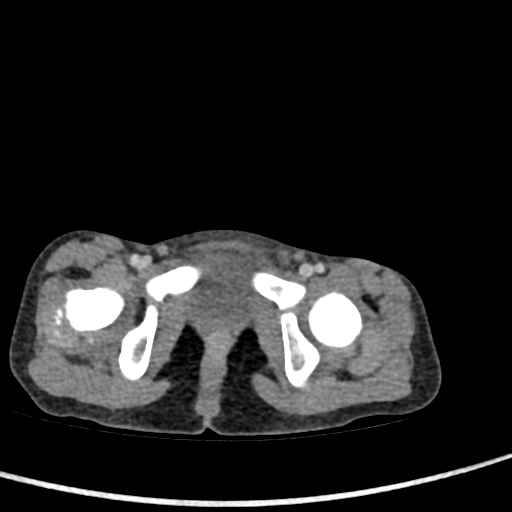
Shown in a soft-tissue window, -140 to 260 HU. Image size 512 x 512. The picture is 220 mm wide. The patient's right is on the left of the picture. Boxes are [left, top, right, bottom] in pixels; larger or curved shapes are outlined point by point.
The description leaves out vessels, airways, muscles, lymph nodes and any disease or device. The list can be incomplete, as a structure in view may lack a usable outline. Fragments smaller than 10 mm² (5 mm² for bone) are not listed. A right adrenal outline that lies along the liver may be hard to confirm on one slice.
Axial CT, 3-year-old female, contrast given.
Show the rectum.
At [207, 331, 230, 356].
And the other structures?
Right proximal femur: [55, 310, 61, 324]; [66, 288, 123, 330]
Urinary bladder: outline 212,253 234,253 252,259 254,265 248,283 252,303 249,318 242,321 201,322 190,316 188,309 190,297 204,276 198,260
Uterus and cervix: [206, 322, 229, 331]
Left proximal femur: [309, 293, 360, 346]
Other bones: outline 151,305 157,312 157,322 148,364 145,371 138,378 129,379 123,374 118,360 121,352 122,340 130,331 138,327 143,322 146,316 146,311; [146, 266, 198, 300]; [254, 273, 305, 309]; [281, 312, 319, 386]
Skin surface: outline 210,229 242,230 317,252 362,258 404,276 423,303 437,351 440,378 431,400 410,413 366,419 327,430 286,436 234,437 115,429 52,415 30,399 12,371 10,339 26,279 46,246 60,236 76,231 156,241